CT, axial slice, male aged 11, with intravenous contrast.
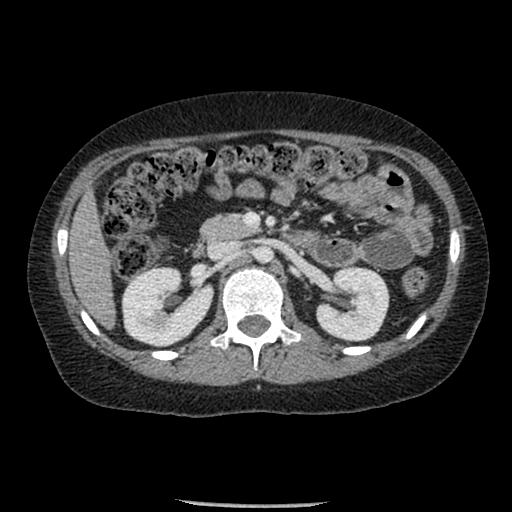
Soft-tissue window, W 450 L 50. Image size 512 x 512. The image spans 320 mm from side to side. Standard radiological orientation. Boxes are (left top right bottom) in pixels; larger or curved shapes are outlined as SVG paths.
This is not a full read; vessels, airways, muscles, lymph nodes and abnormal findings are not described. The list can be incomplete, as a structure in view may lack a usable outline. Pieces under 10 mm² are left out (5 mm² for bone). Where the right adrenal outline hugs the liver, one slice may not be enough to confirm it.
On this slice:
- Spinal canal: outline M253 316L262 317L267 321L266 328L261 333L255 335L246 333L242 329L240 324L244 318Z
- Liver: outline M92 184L99 228L109 261L115 313L113 329L98 321L83 305L74 287L69 267L68 246L74 212L81 197Z
- Pancreas: outline M222 213L239 214L241 221L245 225L260 230V233L241 239L208 240L204 238L200 233V227L203 222L212 216H217Z
- Duodenum: (191 241 205 259)
- Small intestine: outline M219 173L225 174L233 186L247 179L255 180L263 188L266 194L265 198L233 196L221 201L214 200L209 196L207 189L211 183L212 177Z; outline M278 182H288L296 186L295 195L292 200L287 204L283 205L277 203L271 197L272 188Z; outline M386 164H394L404 172L413 199L425 202L430 209L434 241L425 256H416L407 264L391 269L362 258L345 265H334L315 258L284 235L288 231L306 230L359 242L386 228L385 224L348 211L318 194L332 182H353Z
- Large intestine: outline M279 141L355 148L367 155L368 165L354 177L344 180L333 178L314 188L297 181L260 174L209 171L191 193L161 199L159 219L152 228L162 237L159 256L130 279L121 281L117 278L101 215L108 188L133 162L151 154L193 146Z; outline M416 265L423 266L428 270L430 274V281L423 291L411 296L404 290L401 283V277L405 270Z
- Right kidney: outline M156 267H170L178 271L180 280L174 293L180 298H186L205 285H210L213 291L208 309L198 325L188 335L165 347L151 346L131 338L122 319V298L126 287L135 277Z
- Left kidney: outline M348 267L366 268L377 273L382 278L388 294L387 309L378 330L369 338L359 341L344 340L327 333L316 317V307L319 303L326 302L333 307L340 303L341 297L334 283V276L339 270Z
- Bones: (58 230 67 253); (82 312 98 333); (153 351 177 360); outline M251 269L261 270L277 282L282 293L280 318L289 330H294L300 335V338L292 343H286L279 335L274 341L264 343L259 349L255 368L253 352L248 345L236 342L231 337L225 348L211 343L228 328L223 304L227 281L234 274Z with a hole M255 313L264 315L271 325L259 337L254 338L242 333L236 324L245 315Z; (344 346 369 355); (406 316 425 337); (450 231 459 261)
- Skin surface: outline M241 90L314 92L376 106L425 132L462 173L485 227L489 254L487 295L481 319L462 360L446 379L431 390L411 399L351 413H236L184 417L97 405L79 396L61 378L34 315L26 275L32 230L52 183L90 139L123 118L174 100Z